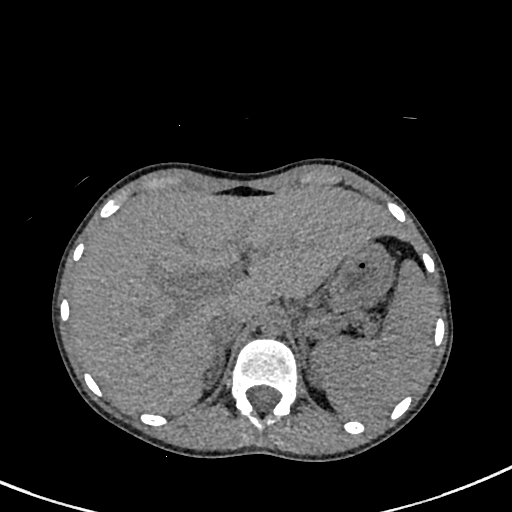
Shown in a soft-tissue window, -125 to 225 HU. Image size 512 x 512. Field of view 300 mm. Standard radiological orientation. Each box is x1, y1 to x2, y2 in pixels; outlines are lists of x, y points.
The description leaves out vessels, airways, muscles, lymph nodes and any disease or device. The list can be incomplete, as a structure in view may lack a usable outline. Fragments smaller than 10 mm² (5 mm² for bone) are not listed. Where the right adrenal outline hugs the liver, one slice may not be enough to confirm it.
CT, axial slice, 14 y, female.
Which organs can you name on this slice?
Vertebral canal, liver, spleen, stomach, pancreas, right adrenal, left adrenal and left kidney.
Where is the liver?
Outline [312, 185, 345, 188, 375, 201, 408, 232, 410, 240, 389, 235, 374, 237, 352, 250, 310, 295, 278, 296, 268, 302, 228, 343, 219, 343, 215, 347, 214, 357, 202, 377, 199, 398, 189, 409, 169, 415, 148, 414, 130, 411, 114, 403, 80, 359, 70, 325, 74, 275, 88, 242, 100, 227, 129, 199, 148, 190, 179, 188, 228, 196, 266, 196]; area 152.4 cm².
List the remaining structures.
- Vertebral canal: outline [257, 385, 270, 386, 279, 391, 279, 401, 273, 408, 268, 411, 261, 411, 255, 409, 248, 399, 248, 390]
- Spleen: outline [405, 259, 413, 260, 422, 271, 431, 299, 433, 319, 425, 354, 407, 389, 388, 408, 364, 418, 343, 415, 331, 403, 320, 374, 311, 364, 312, 350, 318, 342, 337, 336, 376, 339, 384, 329, 400, 265]; area 34.2 cm²
- Stomach: outline [376, 241, 389, 252, 395, 262, 394, 276, 388, 291, 379, 301, 367, 308, 348, 311, 333, 309, 328, 296, 335, 274, 354, 254]; area 11.3 cm²
- Pancreas: outline [312, 309, 326, 310, 342, 316, 351, 312, 370, 310, 381, 317, 382, 323, 379, 332, 374, 336, 368, 336, 360, 327, 349, 326, 333, 336, 313, 339, 305, 333, 303, 328, 304, 316]; area 6.0 cm²
- Right adrenal: outline [218, 346, 222, 346, 224, 348, 224, 368, 221, 375, 213, 386, 210, 389, 206, 390, 203, 384, 204, 378, 208, 369, 216, 358]; area 1.8 cm²
- Left adrenal: outline [294, 329, 299, 331, 308, 343, 308, 363, 310, 369, 307, 371, 304, 370, 302, 365, 299, 347, 293, 332]; area 1.3 cm²
- Left kidney: x1=307 y1=372 x2=320 y2=389
- Bone: x1=60 y1=300 x2=69 y2=319; x1=73 y1=244 x2=83 y2=260; x1=85 y1=374 x2=101 y2=395; x1=101 y1=200 x2=118 y2=217; x1=141 y1=414 x2=165 y2=425; outline [255, 340, 273, 340, 284, 345, 293, 357, 296, 374, 295, 396, 289, 405, 289, 412, 284, 415, 278, 416, 273, 412, 282, 398, 282, 393, 275, 387, 261, 383, 252, 385, 245, 391, 246, 399, 252, 407, 249, 415, 257, 420, 260, 427, 237, 407, 236, 398, 232, 392, 238, 356, 249, 343]; x1=344 y1=421 x2=363 y2=433; x1=388 y1=204 x2=404 y2=221; x1=391 y1=397 x2=410 y2=418; x1=423 y1=254 x2=433 y2=271; x1=435 y1=319 x2=444 y2=344
- Body surface (skin): outline [312, 158, 352, 164, 382, 183, 412, 212, 439, 256, 449, 290, 453, 334, 443, 373, 425, 404, 405, 425, 380, 443, 356, 455, 331, 461, 296, 461, 270, 455, 216, 458, 181, 455, 143, 441, 105, 419, 72, 382, 58, 349, 52, 322, 52, 298, 60, 260, 92, 206, 120, 179, 153, 164, 184, 162, 232, 172, 260, 172]